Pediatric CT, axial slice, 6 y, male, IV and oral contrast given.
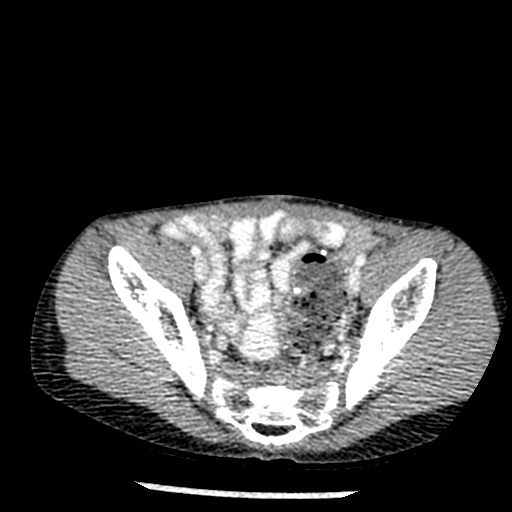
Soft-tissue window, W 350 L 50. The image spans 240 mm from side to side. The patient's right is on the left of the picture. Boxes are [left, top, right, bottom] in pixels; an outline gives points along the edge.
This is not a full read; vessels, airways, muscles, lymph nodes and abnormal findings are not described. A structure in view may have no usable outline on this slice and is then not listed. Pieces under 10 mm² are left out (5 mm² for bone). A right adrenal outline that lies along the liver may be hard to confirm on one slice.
Outlined structures:
Small intestine at outline 279,208 351,227 366,223 373,227 379,240 373,249 358,254 348,265 325,245 300,249 289,269 286,305 279,334 280,353 253,359 238,351 198,311 198,290 210,271 210,258 206,251 199,245 166,235 155,226 184,213 214,212 247,217; 33.4 cm². Large intestine at outline 311,248 326,250 343,266 349,286 349,318 336,339 307,360 296,363 284,354 283,326 288,312 294,262 302,251; 12.9 cm². Rectum: [260, 358, 294, 383]; 1.5 cm². Bones: outline 115,246 121,246 152,279 180,299 197,338 205,369 201,397 172,369 155,342 118,296 108,269 109,253; outline 218,378 234,386 222,389 223,406 240,415 254,405 247,393 250,389 284,386 290,390 303,390 294,407 314,412 318,416 328,399 328,383 335,382 338,389 337,402 335,407 327,412 331,423 328,427 308,433 297,441 279,445 251,440 232,423 217,416 216,411 221,406 214,401 212,390 213,383 with a hole 252,423 283,425 291,429 278,436 265,436 257,432 251,426; [333, 350, 349, 371]; outline 423,258 430,258 436,264 433,297 426,316 399,353 383,367 377,376 379,380 374,384 375,388 369,389 347,408 345,391 348,374 358,359 356,356 360,340 374,304. The skin surface is at outline 254,194 320,198 379,214 435,224 461,238 487,265 504,298 499,332 471,393 433,438 407,451 350,463 300,464 212,457 161,447 122,433 66,407 40,387 30,360 34,313 54,265 86,226 117,212.